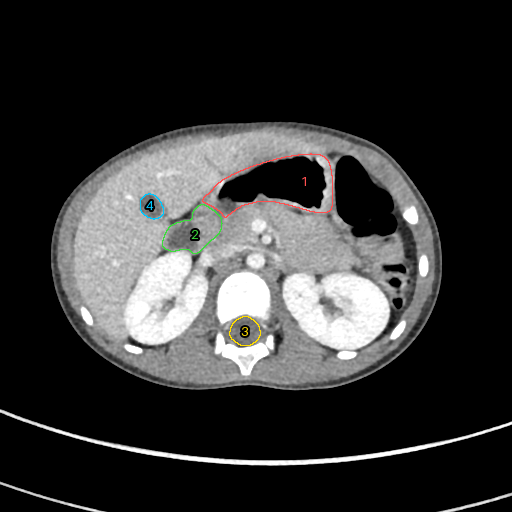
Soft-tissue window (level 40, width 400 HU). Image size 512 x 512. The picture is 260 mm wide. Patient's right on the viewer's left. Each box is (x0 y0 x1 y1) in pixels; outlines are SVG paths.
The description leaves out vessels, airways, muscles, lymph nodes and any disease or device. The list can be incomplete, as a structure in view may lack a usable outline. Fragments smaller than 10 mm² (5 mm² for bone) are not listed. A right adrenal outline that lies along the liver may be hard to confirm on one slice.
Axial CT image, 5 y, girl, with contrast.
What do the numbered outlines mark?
1: stomach
2: duodenum
3: spinal canal
4: gallbladder
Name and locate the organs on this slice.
Spinal canal: outline M242 316L250 317L259 326L260 335L258 339L250 345H240L231 339L229 335L232 323Z
Liver: outline M250 132L280 134L310 142L322 150L279 155L232 171L214 183L192 207L173 218L167 215L156 193H143L137 201L139 212L149 220H165L166 225L157 254L139 272L125 298L121 320L126 336L119 339L110 335L85 304L75 276L74 237L80 218L95 193L116 171L145 156Z
Gallbladder: outline M148 193L155 195L161 202L163 207V214L158 218L153 219L147 217L140 210V199L145 194Z
Stomach: outline M310 153L324 156L330 165L332 206L327 212L309 211L274 201H257L242 205L224 217L202 201L218 182L231 174L276 158Z
Pancreas: outline M261 203H272L284 208L301 221L300 226L294 231H285L278 228L273 223L256 216L249 223L250 230L258 238L255 243H234L222 240L223 225L233 213L244 206Z
Duodenum: outline M200 204L208 206L220 216L222 223L219 233L197 253H192L188 249L175 251L165 249L162 246V240L168 227L176 222L189 220L192 217L193 210Z
Small intestine: outline M305 215H321L329 218L342 238L351 246L382 249L399 241L403 258L380 260L361 269H337L324 273L294 271L283 258L280 233L297 231L303 225L302 217Z
Large intestine: (177 211 191 219); outline M343 154H351L357 158L388 189L398 224L397 237L391 244L383 247L354 245L347 241L335 225L332 219L335 196L334 165Z; outline M385 262L402 263L406 267L411 279L407 302L403 309L400 311H396L392 307L388 295L377 282L372 272L373 268L377 264Z
Right kidney: outline M183 250L190 253L191 264L182 280L181 289L184 290L190 278L196 274L204 275L207 281L201 308L188 327L175 338L159 344L140 342L129 334L124 322L128 299L145 268L161 256Z
Left kidney: outline M342 271L373 282L389 304V317L384 328L369 343L351 350L325 345L308 335L286 307L282 291L284 280L291 274H309L319 284L325 276Z
Skeleton: (81 307 92 324); (125 344 141 353); outline M218 334H221L226 344L230 343L239 348L253 346L257 343L264 344L266 342L267 337L270 335L272 337L273 346L271 348H268V353L260 358L252 366L250 372L247 375H244L242 374L240 367L233 360L224 357L220 352L216 353L215 349Z; outline M234 273H251L264 281L269 291V306L265 312V318L243 313L223 323L220 321L217 313L218 294L224 281Z; (338 350 356 359); (390 321 405 339); (403 206 417 223); (419 255 428 276)
Outer skin contour: outline M252 121L304 122L341 130L378 146L398 163L425 200L439 235L441 279L431 313L414 340L393 360L365 377L334 387L279 389L242 385L185 389L137 377L92 349L73 328L60 305L51 270L52 234L58 214L68 196L85 177L118 152L141 140L184 126Z